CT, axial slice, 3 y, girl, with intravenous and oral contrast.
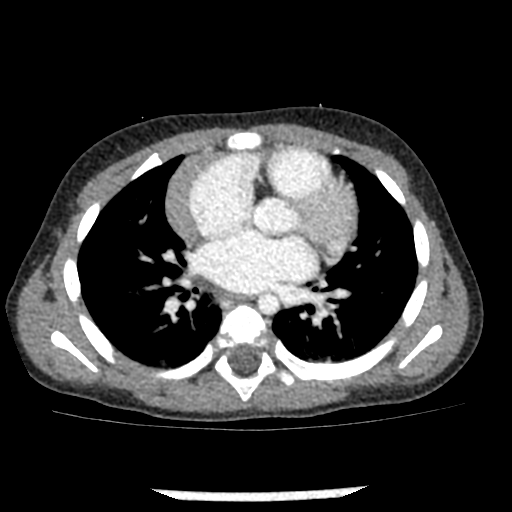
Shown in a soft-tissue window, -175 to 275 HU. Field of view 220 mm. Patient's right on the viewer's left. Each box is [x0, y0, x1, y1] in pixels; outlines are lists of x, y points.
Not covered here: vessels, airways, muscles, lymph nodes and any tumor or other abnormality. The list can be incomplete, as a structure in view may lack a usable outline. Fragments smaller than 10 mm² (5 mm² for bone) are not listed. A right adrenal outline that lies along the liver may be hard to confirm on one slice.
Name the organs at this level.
Right lung, thymus, heart, esophagus and left lung.
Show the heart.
Outline 282,144 317,150 328,159 334,175 349,186 357,207 353,240 333,265 303,283 259,295 223,289 205,279 194,265 193,254 200,245 201,235 190,211 190,188 199,173 222,156.
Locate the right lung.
Outline 174,159 178,163 165,183 163,215 181,246 176,249 168,245 157,256 152,256 134,245 136,253 132,256 140,263 166,268 172,275 163,274 157,281 121,292 138,299 165,292 157,312 162,322 145,331 132,333 127,338 128,344 120,347 103,331 86,304 78,270 80,251 98,217 125,188 147,172 with a hole 152,194 154,200 145,226 139,228 128,222 127,217 137,219 143,215; [130, 336, 144, 350]; outline 199,307 205,310 210,310 213,315 215,312 217,313 219,315 219,322 215,332 208,339 205,338 202,341 198,351 190,352 184,344 183,350 179,353 176,350 174,341 171,342 171,346 165,352 159,352 156,350 150,351 150,344 159,332 174,329 186,316 189,327 185,332 183,342 186,342 190,332 195,335 195,341 197,342 198,329 194,322 194,312.
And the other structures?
- Thymus: outline 214,151 220,151 222,154 196,174 188,190 188,210 198,235 198,240 190,246 178,235 168,220 165,208 168,184 177,167 188,156 199,152
- Esophagus: [217, 290, 255, 303]
- Left lung: [274, 313, 290, 337]; outline 346,161 360,166 383,187 405,215 413,239 413,286 391,326 375,342 370,342 366,336 361,337 359,331 354,332 340,318 344,305 360,289 358,285 346,286 339,275 335,279 333,270 346,256 360,248 356,241 360,236 362,207 352,173 343,165 with a hole 382,230 382,254 373,258 373,243
- Bones: outline 55,331 58,331 63,334 95,366 96,370 93,371 67,350 56,346 52,342 52,334; [64, 260, 79, 300]; [78, 204, 99, 240]; outline 81,316 87,318 107,340 111,347 111,354 113,359 111,361 109,361 101,355 92,345 80,324; [134, 154, 160, 177]; outline 208,346 211,347 211,358 205,365 196,372 186,377 178,379 166,378 160,375 163,372 174,370 188,364 197,358; outline 263,354 268,355 271,359 274,369 259,382 248,398 243,399 236,389 220,374 216,368 216,363 221,357 224,356 234,376 237,378 252,378 258,373 258,369 262,361; [218, 306, 265, 347]; [228, 132, 259, 149]; outline 390,340 393,342 390,349 370,368 350,377 333,380 302,379 279,359 275,353 276,344 279,342 292,355 303,361 316,364 338,364 356,359; [281, 373, 293, 384]; [377, 170, 404, 202]; outline 433,326 439,326 441,328 440,336 435,341 421,350 404,366 401,367 400,363; outline 422,281 424,281 427,285 425,297 418,314 414,320 408,325 404,321 403,313 412,294; [414, 222, 429, 265]
- Skin surface: outline 298,106 344,110 382,124 409,146 429,173 481,297 479,338 461,368 431,393 404,403 350,409 310,418 242,422 192,422 151,417 60,393 38,381 19,351 7,315 6,299 58,186 76,160 106,136 153,118